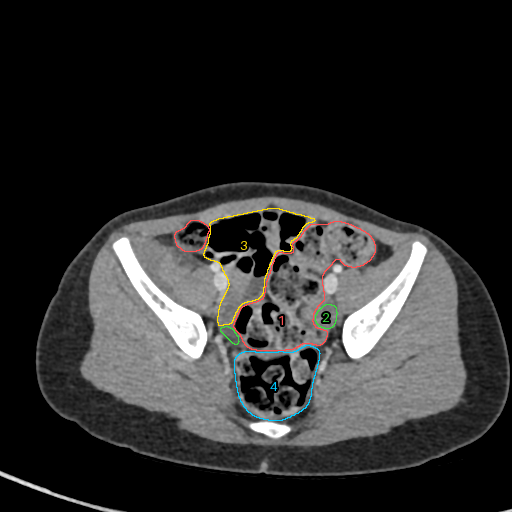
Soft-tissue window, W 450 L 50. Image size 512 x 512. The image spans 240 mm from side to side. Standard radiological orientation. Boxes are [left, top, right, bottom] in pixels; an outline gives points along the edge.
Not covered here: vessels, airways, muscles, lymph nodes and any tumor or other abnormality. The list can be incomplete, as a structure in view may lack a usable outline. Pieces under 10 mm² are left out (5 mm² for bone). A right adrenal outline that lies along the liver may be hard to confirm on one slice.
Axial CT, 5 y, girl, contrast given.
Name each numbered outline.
1: large intestine
2: gonads (ovaries)
3: small intestine
4: rectum
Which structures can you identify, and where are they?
- Large intestine: [174, 220, 209, 251]; outline 333,221 351,224 368,233 374,241 375,252 363,265 351,267 336,259 324,272 324,300 315,310 312,320 316,327 327,331 325,341 320,345 303,343 285,350 247,347 233,324 242,306 263,297 276,254 292,252 292,243 310,224; 22.2 cm²
- Small intestine: outline 267,208 279,208 315,220 307,223 291,241 290,251 275,252 264,279 262,295 243,303 231,323 218,325 219,305 229,284 220,264 203,255 210,233 209,223 218,218; 14.0 cm²
- Gonads (ovaries): [220, 326, 239, 344]; [315, 304, 337, 328]; 1.5 cm²
- Rectum: outline 305,345 317,348 320,353 306,407 282,420 263,419 248,412 237,392 235,357 244,351 292,352; 11.1 cm²
- Bones: outline 123,237 129,241 138,263 155,286 172,301 195,312 201,318 207,338 198,357 192,358 182,350 130,281 113,248 113,244; [250, 422, 289, 437]; outline 417,241 425,247 426,252 400,310 368,352 358,358 351,357 342,340 344,322 351,314 379,295 397,277 410,257 413,243
- Skin surface: outline 232,182 290,183 327,190 424,228 462,256 485,286 510,344 510,400 493,424 471,443 409,471 338,479 287,479 215,473 146,459 98,441 56,412 40,389 35,353 48,305 74,257 106,223 120,214